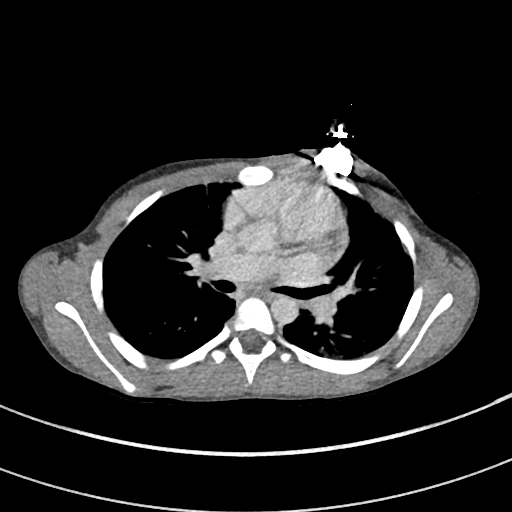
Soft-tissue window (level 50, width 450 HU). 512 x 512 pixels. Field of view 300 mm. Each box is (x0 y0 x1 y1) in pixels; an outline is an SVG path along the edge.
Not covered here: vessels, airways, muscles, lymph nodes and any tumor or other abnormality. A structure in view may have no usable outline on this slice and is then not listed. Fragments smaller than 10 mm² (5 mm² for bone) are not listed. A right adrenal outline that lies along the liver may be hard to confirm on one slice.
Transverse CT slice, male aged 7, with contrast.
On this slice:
[{"structure": "vertebral canal", "location": ["(240 330 262 350)"]},
{"structure": "right lung", "location": ["outline M209 184L230 186L219 211L220 228L203 251L187 252L179 246L186 255L174 259L190 266L183 273L195 278L199 288L207 284L214 289L213 282L219 280L230 282L233 289L224 293L235 304L233 313L214 336L192 351L180 357L149 355L125 338L106 311L104 259L120 234L155 202L184 188L199 185L207 188Z"]},
{"structure": "left lung", "location": ["outline M343 193L365 202L392 226L411 262L413 273L411 295L392 335L378 347L353 356L331 353L323 346L314 353L309 351L289 341L284 335V328L303 312L313 319L314 325L334 334L338 303L361 289L356 285L359 263L344 283L336 284L326 293L302 299L280 291L282 287L313 288L334 282L335 275L331 270L341 260L351 241L348 207L341 196Z"]},
{"structure": "heart", "location": ["outline M282 181L310 182L328 189L338 199L345 216L347 241L342 254L325 272L304 281L280 283L253 277L235 260L226 239L224 211L228 199L239 190Z"]},
{"structure": "esophagus", "location": ["(254 289 272 299)"]},
{"structure": "bone", "location": ["outline M58 302L68 303L76 310L87 332L100 353L128 382L134 386L135 388L132 391L129 392L124 388L116 375L98 356L90 345L88 339L80 326L72 318L61 313L55 308V305Z", "(90 261 101 309)", "outline M110 333L120 337L135 349L143 357L145 367H138L125 358L112 343L109 335Z", "outline M158 191L161 192L160 195L150 205L128 221V217L136 206L147 197Z", "outline M226 326L229 329V334L227 337L210 349L202 359L182 367L173 369L169 367L170 364L194 352L216 337Z", "(212 351 225 363)", "outline M235 337L237 338L242 348V352L247 355L260 354L268 341H271L275 346L274 351L265 357L258 364L250 383L248 381L244 367L231 351L229 346Z", "(235 298 273 333)", "(239 166 272 186)", "outline M280 340L322 358L344 361L360 360L374 356H377V358L374 362L361 371L351 374H337L313 367L307 363L302 362L298 358L296 353Z", "(281 354 289 361)", "(328 178 357 193)", "outline M397 221L405 227L413 241L414 258L410 254L407 246L402 241L396 230L395 223Z", "outline M447 293L451 294L452 296V301L450 305L434 318L427 327L413 351L401 365L397 366V364L414 342L429 315L438 302Z", "outline M419 288H421L422 290V299L419 309L411 325L400 337L398 334L400 324L414 292Z"]},
{"structure": "body surface (skin)", "location": ["outline M334 142L344 144L383 174L421 218L456 245L475 269L479 283L475 315L461 339L439 360L379 389L344 399L202 402L125 395L68 370L44 347L20 304V273L35 253L78 232L121 184L142 172L171 162L270 156L311 150Z"]}]